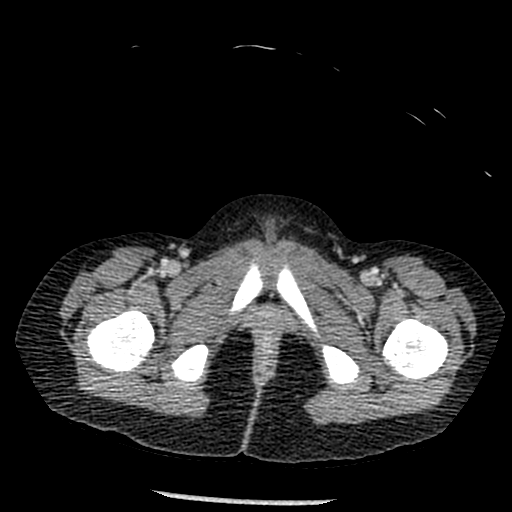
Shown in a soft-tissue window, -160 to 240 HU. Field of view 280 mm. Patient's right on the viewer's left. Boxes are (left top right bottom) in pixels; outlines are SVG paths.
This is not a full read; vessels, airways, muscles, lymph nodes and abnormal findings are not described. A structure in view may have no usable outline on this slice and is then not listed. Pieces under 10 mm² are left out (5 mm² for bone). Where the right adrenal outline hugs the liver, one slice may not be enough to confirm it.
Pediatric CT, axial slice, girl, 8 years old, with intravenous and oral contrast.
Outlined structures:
The upper right femur is at outline M130 311L139 312L148 320L153 332L151 347L145 358L130 369L115 370L104 367L94 358L89 345V337L100 324Z. Upper left femur at outline M408 320H415L431 328L443 338L446 345V354L441 364L436 370L422 377L403 375L388 362L383 352L396 327L401 322Z. Remaining bones at (172 344 208 381); outline M252 265L257 267L260 274L259 278L262 286L257 294L248 303L238 309H233V301L235 295Z; outline M285 268L290 272L299 292L305 301L309 315L312 320V327L282 296L278 290L277 284L279 274Z; (323 346 358 383). Body surface (skin): outline M254 194H280L306 200L356 240H406L445 250L465 261L487 284L501 309L499 332L471 393L437 434L377 455L340 461L272 463L242 456L195 457L144 447L114 433L70 421L46 402L20 354L17 329L28 300L54 263L72 249L102 238L135 232L174 236L191 234L226 204Z.